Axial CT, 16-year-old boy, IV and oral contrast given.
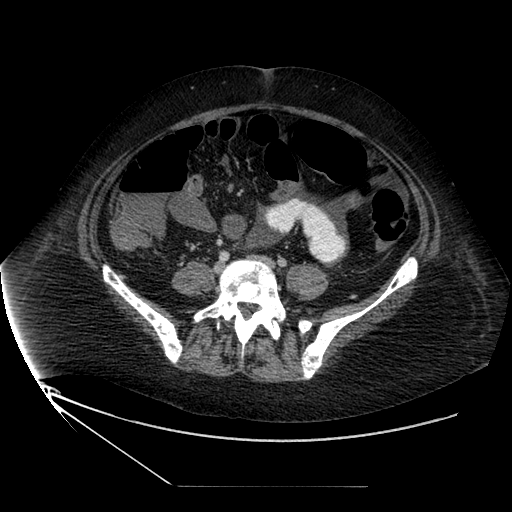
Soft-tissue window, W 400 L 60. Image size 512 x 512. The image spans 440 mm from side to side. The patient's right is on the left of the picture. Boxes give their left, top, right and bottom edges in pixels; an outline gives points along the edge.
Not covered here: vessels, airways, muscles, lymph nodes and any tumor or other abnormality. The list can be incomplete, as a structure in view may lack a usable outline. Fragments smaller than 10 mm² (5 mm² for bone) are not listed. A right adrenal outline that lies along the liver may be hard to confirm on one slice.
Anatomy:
[{"structure": "small intestine", "location": ["outline (198, 173) (203, 179) (203, 199) (217, 225) (214, 232) (202, 231) (178, 221) (173, 217) (168, 209) (168, 200) (172, 196) (181, 192) (188, 184) (190, 178)", "outline (259, 112) (269, 112) (278, 119) (281, 137) (299, 168) (302, 196) (322, 207) (343, 236) (346, 254) (339, 262) (324, 265) (317, 261) (308, 250) (299, 223) (286, 234) (263, 223) (262, 209) (270, 202) (276, 184) (264, 172) (262, 150) (248, 141) (243, 125) (231, 140) (205, 138) (194, 151) (176, 131) (183, 126) (225, 116) (244, 121)", "left=220, top=213, right=247, bottom=239"]},
{"structure": "large intestine", "location": ["outline (170, 133) (175, 133) (187, 147) (189, 178) (180, 190) (170, 193) (165, 199) (165, 239) (159, 240) (150, 233) (137, 232) (135, 251) (119, 252) (112, 246) (109, 230) (109, 219) (117, 208) (118, 180) (137, 153)", "outline (303, 117) (336, 124) (356, 136) (366, 146) (369, 163) (363, 176) (353, 186) (344, 187) (329, 182) (296, 157) (292, 148) (291, 132) (296, 122)", "left=369, top=187, right=409, bottom=251"]},
{"structure": "skeleton", "location": ["outline (104, 265) (110, 267) (132, 293) (173, 324) (176, 336) (182, 348) (177, 360) (174, 363) (165, 354) (163, 344) (154, 327) (104, 280)", "outline (242, 260) (260, 262) (269, 267) (285, 311) (285, 317) (277, 323) (280, 328) (278, 338) (274, 339) (268, 329) (258, 324) (244, 344) (243, 354) (242, 344) (234, 327) (236, 317) (234, 315) (228, 320) (222, 315) (206, 316) (199, 321) (194, 319) (197, 312) (214, 303) (219, 297) (222, 270) with a hole (240, 301) (254, 302) (262, 308) (250, 317) (244, 318) (237, 307)", "left=298, top=320, right=311, bottom=333", "outline (409, 258) (414, 258) (417, 263) (416, 276) (387, 295) (358, 318) (343, 326) (332, 338) (326, 348) (322, 356) (321, 364) (309, 378) (304, 377) (302, 357) (306, 348) (315, 340) (320, 326) (331, 321) (335, 317) (343, 317) (361, 311) (373, 303) (387, 289) (397, 271)"]},
{"structure": "outer skin contour", "location": ["outline (232, 65) (259, 68) (299, 66) (341, 76) (383, 98) (424, 136) (447, 170) (510, 283) (499, 333) (482, 369) (397, 407) (352, 419) (307, 425) (276, 425) (191, 415) (96, 377) (35, 379) (16, 342) (2, 301) (1, 260) (28, 233) (92, 141) (122, 110) (175, 78)"]}]